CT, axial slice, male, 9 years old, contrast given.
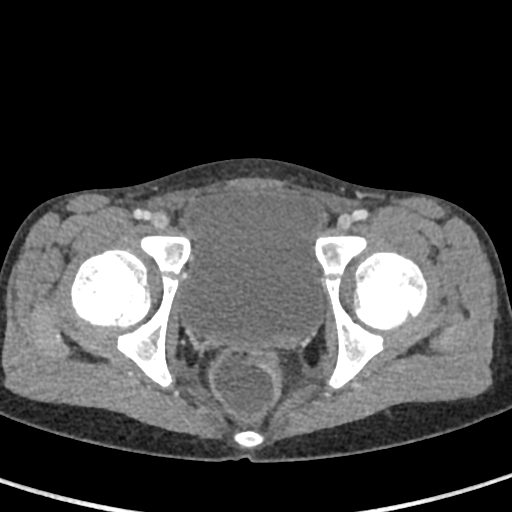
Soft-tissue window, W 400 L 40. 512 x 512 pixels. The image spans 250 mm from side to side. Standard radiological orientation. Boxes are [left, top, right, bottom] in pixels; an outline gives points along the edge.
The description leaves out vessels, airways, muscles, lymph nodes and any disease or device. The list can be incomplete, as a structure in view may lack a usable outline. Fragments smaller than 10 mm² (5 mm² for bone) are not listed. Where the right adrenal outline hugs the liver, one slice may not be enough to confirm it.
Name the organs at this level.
Bladder, rectum, head of the right femur and head of the left femur.
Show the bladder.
Outline 246,191 313,198 328,215 327,223 313,240 323,314 316,328 294,349 214,345 191,331 180,313 180,293 195,260 195,244 186,224 186,210 203,195.
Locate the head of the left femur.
Outline 379,252 399,254 411,260 423,274 427,285 427,298 422,310 414,319 397,329 382,330 366,325 356,315 353,305 356,269 366,258.
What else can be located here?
- Rectum: outline 233,347 272,350 277,353 279,359 281,393 277,403 257,427 244,425 230,417 219,405 210,388 209,370 212,362 222,350
- Head of the right femur: outline 114,249 134,254 147,270 150,308 137,324 128,327 102,327 87,323 77,314 71,301 72,284 82,263 90,257
- Remaining bones: outline 163,276 177,280 177,287 171,301 165,331 165,363 171,378 171,381 166,386 153,380 117,347 119,336 131,333 147,323 159,309 164,293; [141, 236, 190, 273]; [236, 431, 261, 445]; [315, 236, 366, 274]; outline 338,278 338,300 342,309 355,324 371,334 380,336 382,338 382,349 373,355 353,377 336,388 329,382 337,363 338,334 326,280
- Body surface (skin): outline 238,158 279,160 356,184 428,194 451,202 472,215 489,236 510,286 510,411 450,433 398,447 288,463 202,462 154,457 76,441 1,417 1,256 27,216 44,202 63,194 137,184 193,166